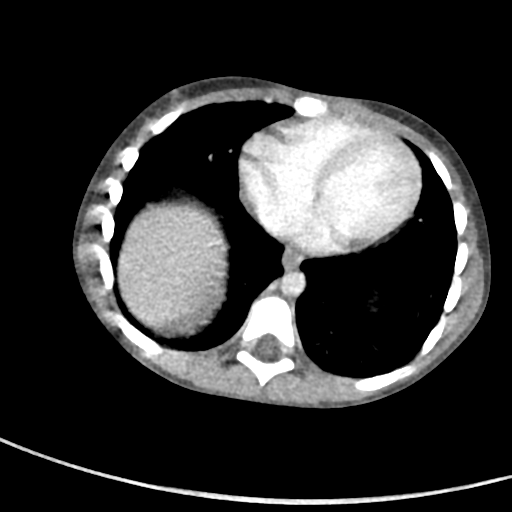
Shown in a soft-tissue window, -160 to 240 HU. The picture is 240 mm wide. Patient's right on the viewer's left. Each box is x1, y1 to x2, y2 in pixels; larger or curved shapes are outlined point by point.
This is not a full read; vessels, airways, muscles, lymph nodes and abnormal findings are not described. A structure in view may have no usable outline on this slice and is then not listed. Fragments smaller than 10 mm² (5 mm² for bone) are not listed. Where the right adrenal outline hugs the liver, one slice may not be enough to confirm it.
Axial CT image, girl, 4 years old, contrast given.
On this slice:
- Spinal canal: outline [264, 335, 274, 336, 280, 343, 280, 354, 276, 359, 272, 361, 264, 361, 260, 359, 256, 355, 254, 350, 256, 341, 261, 336]
- Right lung: outline [244, 102, 274, 105, 289, 111, 288, 115, 252, 131, 241, 142, 235, 158, 237, 201, 248, 217, 279, 246, 276, 262, 280, 273, 250, 300, 243, 320, 229, 336, 202, 346, 196, 340, 211, 328, 224, 306, 232, 301, 236, 242, 224, 208, 211, 194, 188, 183, 164, 183, 157, 191, 145, 193, 125, 222, 119, 243, 115, 246, 116, 211, 124, 193, 124, 184, 140, 153, 157, 136, 180, 117, 206, 106]
- Left lung: outline [421, 157, 430, 162, 447, 193, 455, 228, 453, 268, 437, 318, 430, 324, 417, 349, 406, 359, 391, 356, 384, 361, 361, 355, 356, 348, 359, 340, 379, 356, 381, 350, 370, 336, 361, 335, 358, 328, 364, 326, 371, 332, 380, 331, 388, 335, 400, 307, 393, 284, 381, 273, 361, 289, 345, 295, 341, 309, 330, 314, 349, 344, 346, 350, 353, 363, 344, 370, 326, 367, 307, 351, 298, 328, 296, 305, 310, 286, 302, 265, 307, 260, 357, 256, 393, 240, 413, 220, 422, 225, 424, 219, 416, 212, 424, 188] with a hole [320, 334, 324, 336, 325, 344, 315, 347, 313, 343]
- Heart: outline [302, 118, 363, 124, 404, 143, 414, 154, 421, 173, 419, 195, 411, 214, 371, 245, 335, 255, 306, 253, 270, 233, 244, 202, 239, 179, 241, 151, 246, 141, 260, 130]
- Esophagus: x1=283 y1=248 x2=300 y2=268
- Right nipple region: x1=171 y1=89 x2=178 y2=97
- Liver: outline [174, 199, 200, 205, 217, 221, 226, 241, 227, 273, 223, 301, 213, 319, 193, 333, 170, 337, 150, 329, 128, 309, 119, 287, 118, 266, 127, 232, 139, 212, 157, 202]
- Bones: x1=92 y1=245 x2=112 y2=289; x1=93 y1=206 x2=113 y2=241; x1=106 y1=178 x2=122 y2=204; outline [117, 314, 154, 342, 162, 351, 156, 355, 152, 355, 149, 357, 147, 356, 144, 350, 128, 338, 123, 332, 113, 317]; x1=121 y1=147 x2=137 y2=170; x1=150 y1=108 x2=182 y2=133; outline [241, 351, 247, 352, 255, 359, 266, 364, 272, 364, 284, 358, 287, 358, 293, 363, 293, 367, 286, 371, 275, 374, 263, 385, 261, 385, 256, 375, 237, 358, 238, 353]; outline [266, 297, 277, 297, 283, 300, 290, 309, 291, 325, 293, 329, 293, 345, 291, 347, 282, 343, 275, 335, 269, 332, 252, 340, 244, 341, 243, 333, 247, 325, 247, 320, 251, 314, 252, 307, 256, 302]; outline [303, 97, 319, 100, 325, 104, 325, 111, 319, 116, 309, 116, 299, 113, 294, 104, 297, 100]; outline [407, 366, 410, 366, 414, 369, 409, 374, 400, 377, 395, 381, 378, 389, 359, 390, 355, 386, 356, 382, 361, 380, 387, 374]; x1=422 y1=316 x2=446 y2=354; x1=429 y1=152 x2=452 y2=188; outline [462, 243, 466, 245, 468, 249, 468, 254, 465, 265, 457, 275, 461, 280, 460, 295, 455, 305, 449, 311, 446, 311, 444, 305, 448, 292, 454, 281, 456, 255, 459, 246]; x1=454 y1=202 x2=466 y2=234
- Skin surface: outline [228, 76, 260, 78, 297, 88, 390, 104, 435, 129, 463, 162, 477, 192, 487, 229, 490, 254, 487, 301, 465, 339, 437, 366, 410, 385, 373, 401, 336, 408, 277, 406, 202, 393, 178, 385, 136, 360, 105, 329, 89, 306, 74, 269, 72, 241, 82, 199, 105, 153, 124, 128, 160, 96, 191, 82]